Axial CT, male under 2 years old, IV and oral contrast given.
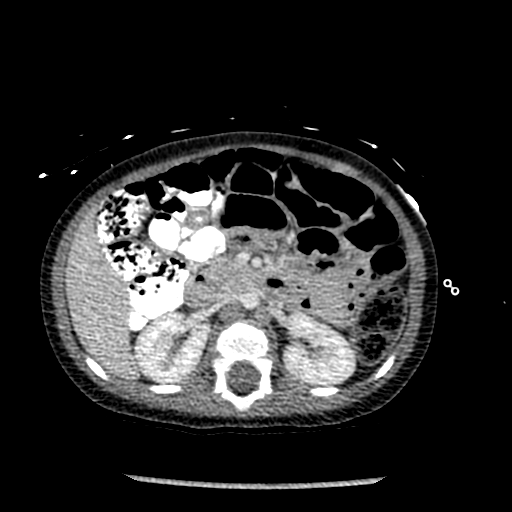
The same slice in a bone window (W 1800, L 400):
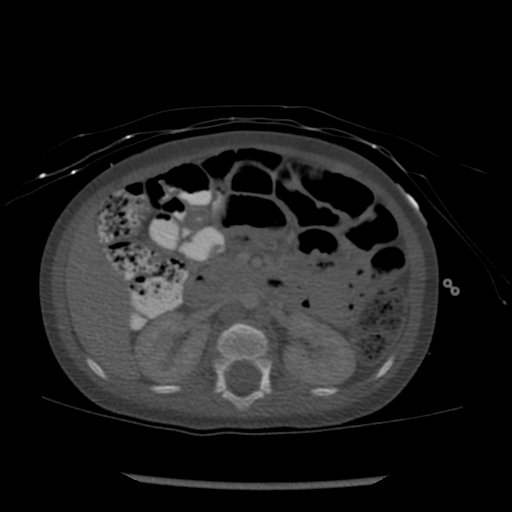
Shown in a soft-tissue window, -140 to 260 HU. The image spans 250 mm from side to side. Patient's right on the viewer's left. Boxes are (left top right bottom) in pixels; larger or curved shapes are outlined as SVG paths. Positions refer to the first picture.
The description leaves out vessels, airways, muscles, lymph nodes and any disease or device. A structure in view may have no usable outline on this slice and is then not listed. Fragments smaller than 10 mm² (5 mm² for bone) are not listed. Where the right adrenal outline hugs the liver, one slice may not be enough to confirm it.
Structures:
- Spinal canal: (225 360 260 391)
- Liver: outline M90 208L97 247L123 289L129 350L139 374L134 380L106 370L84 348L71 322L65 291L66 263L75 232Z
- Duodenum: outline M217 261H229L251 269H259L269 263L283 264L295 272L297 292L288 302L279 303L258 289L239 288L224 292L197 305L188 303L185 299V286L190 275L197 269Z
- Small intestine: outline M289 156L362 180L394 213L400 225L398 244L407 254L405 271L394 282L370 289L354 312L349 327L343 331L304 311H285V306L299 292L298 274L289 264L265 261L259 254L245 251L230 257L195 262L159 245L147 233L153 212L145 191L147 176L193 160L213 182L221 184L229 179L239 164L253 163L274 174Z
- Large intestine: outline M138 179L143 181L151 208L142 228L144 236L182 258L190 271L183 285V304L157 315L137 333H132L128 326L126 292L100 249L93 208L111 191Z; outline M238 146H257L266 148L283 154L285 158L274 172L250 161L240 162L234 166L224 182L213 180L198 163V161L205 156L226 148Z; outline M395 283L403 286L408 294V307L403 330L394 346L378 364L373 367L363 366L358 362L350 343L353 318L372 290Z
- Right kidney: outline M170 311L189 314L205 320L210 325L205 346L192 370L180 381L164 384L155 382L142 373L134 358L133 345L146 326Z
- Left kidney: outline M293 312L307 314L344 337L356 362L353 373L347 379L335 385H311L296 378L286 368L283 363V353L288 338L286 320Z
- Bones: (86 358 107 379); (150 385 180 393); outline M236 322L246 323L263 332L268 348L265 355L261 357L271 361L269 373L271 392L255 399L244 409H239L231 401L222 397L220 392L214 391L217 380L214 361L223 356L216 348L217 341L220 334Z with a hole M237 359L249 360L262 374L259 389L243 398L234 395L226 388L225 384L224 373L229 365Z; (311 387 337 396); (375 356 393 377)
- Skin surface: outline M232 130L296 133L347 148L377 166L419 208L431 237L439 274L435 320L429 344L416 370L401 390L379 409L357 419L318 427L197 429L110 411L88 398L60 365L44 325L40 271L49 236L65 208L94 178L134 154L177 138Z